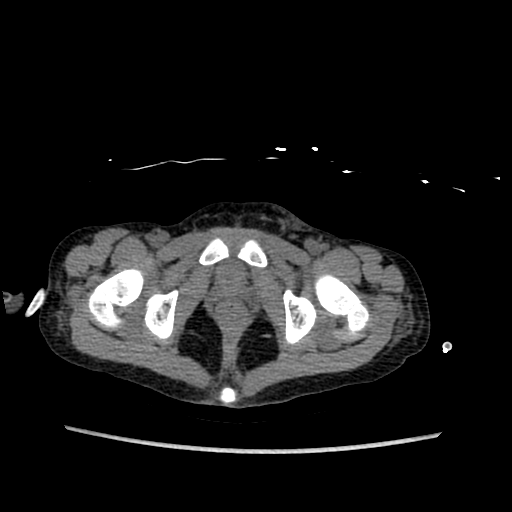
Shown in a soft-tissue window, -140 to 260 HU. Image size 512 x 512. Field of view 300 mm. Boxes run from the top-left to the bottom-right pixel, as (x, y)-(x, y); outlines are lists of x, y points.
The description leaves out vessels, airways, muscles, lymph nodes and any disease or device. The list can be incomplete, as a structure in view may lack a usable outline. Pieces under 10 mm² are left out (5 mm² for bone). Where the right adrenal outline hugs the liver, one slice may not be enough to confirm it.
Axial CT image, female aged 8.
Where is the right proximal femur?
Outline (126, 269) (136, 269) (143, 274) (142, 288) (139, 295) (129, 303) (122, 305) (113, 303) (111, 305) (113, 311) (122, 321) (122, 324) (118, 328) (111, 328) (99, 321) (90, 310) (90, 293) (101, 283).
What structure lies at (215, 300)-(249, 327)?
Rectum.
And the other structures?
Urinary bladder: (215, 259)-(247, 286)
Left proximal femur: outline (321, 275) (330, 275) (340, 280) (368, 310) (369, 317) (360, 331) (348, 328) (347, 316) (345, 314) (333, 313) (322, 306) (319, 302) (315, 290) (315, 281) (316, 278)
Other bones: (145, 290)-(177, 338); (199, 239)-(228, 264); (221, 388)-(234, 401); (238, 240)-(267, 267); (283, 290)-(315, 343)
Skin surface: outline (218, 202) (275, 204) (321, 230) (400, 254) (417, 273) (427, 299) (429, 336) (425, 344) (396, 369) (373, 381) (245, 409) (179, 401) (135, 383) (79, 367) (50, 348) (40, 328) (40, 309) (50, 288) (50, 260) (56, 247) (69, 234) (88, 226) (120, 222) (167, 225)